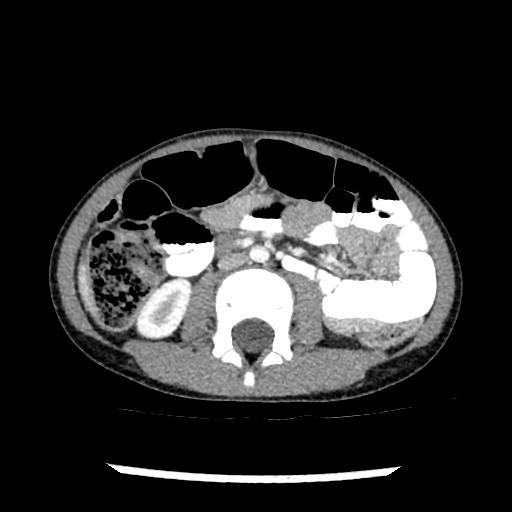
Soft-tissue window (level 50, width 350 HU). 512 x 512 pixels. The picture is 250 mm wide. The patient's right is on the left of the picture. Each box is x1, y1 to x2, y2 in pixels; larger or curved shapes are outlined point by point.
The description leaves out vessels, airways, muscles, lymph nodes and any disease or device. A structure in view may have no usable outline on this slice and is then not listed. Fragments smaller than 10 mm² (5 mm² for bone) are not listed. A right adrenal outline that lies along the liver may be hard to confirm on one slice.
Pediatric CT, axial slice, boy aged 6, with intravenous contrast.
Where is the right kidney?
Outline [176, 278, 186, 279, 190, 283, 187, 304, 177, 325, 171, 333, 161, 338, 149, 338, 142, 335, 137, 329, 137, 321, 144, 304, 159, 287]; area 5.3 cm².
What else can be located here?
- Liver: outline [82, 257, 84, 259, 85, 264, 90, 311, 88, 311, 82, 302, 78, 289, 78, 269]; area 1.0 cm²
- Small bowel: outline [338, 158, 364, 164, 385, 176, 417, 222, 436, 274, 435, 296, 425, 313, 372, 329, 355, 328, 350, 334, 339, 333, 328, 328, 322, 320, 323, 294, 320, 286, 311, 278, 282, 266, 284, 256, 288, 255, 341, 278, 364, 280, 366, 270, 353, 264, 337, 245, 319, 247, 271, 231, 237, 229, 237, 242, 230, 250, 199, 273, 174, 276, 168, 272, 166, 256, 152, 236, 151, 225, 147, 221, 128, 218, 121, 210, 121, 193, 134, 179, 149, 182, 178, 211, 191, 217, 244, 194, 271, 195, 280, 203, 321, 204, 335, 184]; area 58.0 cm²
- Large bowel: outline [117, 190, 120, 191, 119, 213, 128, 220, 149, 224, 151, 237, 164, 257, 165, 275, 146, 297, 130, 324, 113, 332, 104, 329, 94, 315, 86, 249, 96, 231, 94, 219, 97, 212]; outline [252, 137, 282, 138, 333, 155, 333, 184, 325, 197, 318, 202, 297, 201, 262, 182, 255, 182, 223, 203, 189, 210, 177, 207, 164, 191, 141, 174, 142, 163, 148, 158]; outline [420, 316, 424, 319, 421, 326, 413, 334, 394, 345, 388, 347, 372, 347, 364, 345, 360, 342, 360, 336, 366, 332, 384, 328, 391, 324]; area 43.6 cm²
- Bone: outline [249, 269, 282, 278, 291, 292, 292, 311, 287, 334, 292, 355, 288, 360, 281, 356, 282, 361, 278, 364, 263, 365, 264, 359, 272, 351, 275, 334, 265, 320, 255, 316, 246, 317, 231, 328, 232, 349, 240, 358, 239, 366, 225, 362, 220, 356, 213, 354, 213, 338, 218, 328, 218, 290, 228, 276]; x1=244 y1=372 x2=253 y2=385
- Body surface (skin): outline [214, 129, 247, 130, 271, 136, 304, 134, 331, 140, 401, 178, 428, 201, 453, 242, 461, 269, 457, 317, 444, 344, 430, 361, 389, 387, 342, 401, 208, 401, 178, 397, 136, 383, 101, 366, 76, 346, 58, 319, 49, 286, 51, 253, 66, 218, 86, 192, 117, 166, 180, 136]